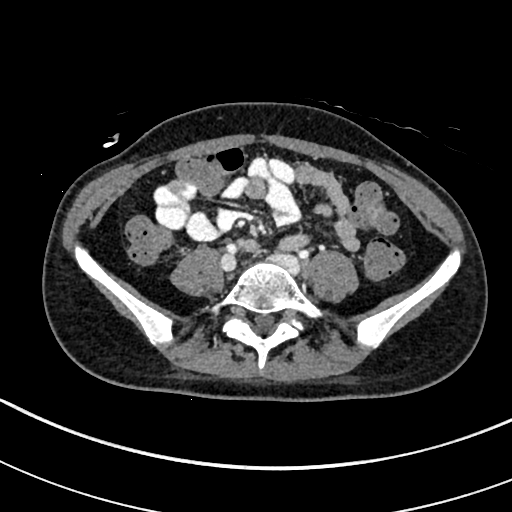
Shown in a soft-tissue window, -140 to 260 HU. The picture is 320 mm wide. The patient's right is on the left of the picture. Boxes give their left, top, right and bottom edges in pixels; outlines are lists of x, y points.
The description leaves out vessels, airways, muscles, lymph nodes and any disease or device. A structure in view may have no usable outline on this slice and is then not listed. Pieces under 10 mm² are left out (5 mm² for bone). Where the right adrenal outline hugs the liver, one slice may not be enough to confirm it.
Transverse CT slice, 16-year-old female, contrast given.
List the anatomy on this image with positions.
- Small intestine: outline (175, 178) (197, 190) (195, 198) (188, 202) (189, 208) (194, 214) (202, 211) (214, 223) (216, 208) (223, 207) (251, 214) (252, 220) (248, 221) (239, 217) (233, 222) (229, 231) (208, 242) (191, 238) (182, 227) (177, 230) (169, 228) (155, 218) (157, 204) (152, 197) (152, 192) (154, 188) (163, 186); outline (257, 156) (267, 160) (276, 158) (293, 168) (299, 163) (308, 162) (326, 172) (332, 172) (349, 201) (345, 217) (357, 232) (356, 236) (360, 241) (358, 250) (350, 252) (340, 243) (333, 227) (338, 218) (335, 211) (325, 217) (312, 210) (319, 202) (331, 202) (320, 186) (294, 182) (287, 185) (301, 219) (281, 227) (276, 225) (262, 198) (249, 198) (243, 191) (236, 199) (219, 197) (224, 188) (244, 172); left=244, top=239, right=259, bottom=252; outline (292, 233) (309, 234) (311, 236) (311, 240) (305, 247) (301, 249) (290, 252) (281, 251) (277, 245) (278, 241) (281, 237)
- Large intestine: outline (136, 214) (144, 214) (148, 216) (154, 224) (164, 226) (172, 235) (173, 244) (170, 247) (163, 249) (159, 253) (157, 261) (152, 265) (139, 265) (127, 256) (127, 251) (132, 244) (126, 237) (124, 227) (127, 220); outline (236, 146) (244, 149) (245, 164) (215, 195) (204, 195) (193, 185) (180, 178) (174, 171) (174, 165) (180, 158) (202, 158); outline (365, 180) (379, 184) (387, 210) (399, 216) (400, 224) (397, 230) (391, 235) (383, 236) (401, 248) (406, 258) (405, 264) (398, 271) (379, 281) (372, 281) (366, 277) (364, 257) (368, 240) (373, 236) (383, 235) (374, 228) (361, 230) (347, 218) (348, 209) (355, 200) (355, 190)
- Skeleton: outline (77, 247) (85, 251) (109, 277) (128, 293) (168, 318) (171, 321) (171, 339) (168, 341) (157, 341) (152, 343) (133, 312) (111, 290) (92, 277) (80, 266) (75, 255); outline (260, 263) (269, 263) (283, 268) (301, 293) (323, 314) (322, 316) (316, 318) (294, 308) (283, 308) (263, 313) (237, 303) (222, 303) (245, 271); outline (233, 319) (237, 319) (246, 323) (250, 329) (263, 340) (269, 337) (281, 323) (288, 324) (298, 333) (296, 336) (288, 338) (271, 347) (266, 354) (264, 364) (261, 368) (258, 365) (257, 350) (251, 345) (234, 337) (230, 337) (223, 330) (224, 325) (228, 321); left=292, top=320, right=302, bottom=329; outline (455, 251) (459, 253) (459, 265) (455, 272) (442, 285) (407, 310) (393, 324) (376, 346) (367, 345) (358, 340) (358, 326) (363, 320) (390, 308) (416, 292)
- Outer skin contour: outline (228, 102) (299, 102) (338, 112) (360, 124) (414, 164) (457, 203) (471, 225) (483, 258) (487, 278) (487, 312) (476, 345) (455, 371) (434, 385) (394, 397) (244, 401) (121, 387) (95, 377) (66, 354) (52, 332) (42, 299) (46, 244) (65, 193) (87, 170) (119, 154) (157, 124) (183, 112)